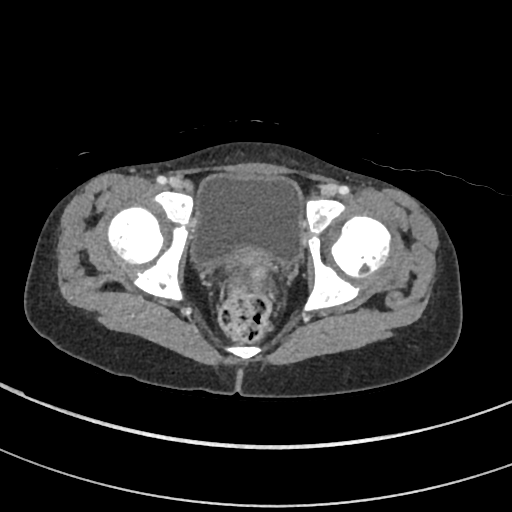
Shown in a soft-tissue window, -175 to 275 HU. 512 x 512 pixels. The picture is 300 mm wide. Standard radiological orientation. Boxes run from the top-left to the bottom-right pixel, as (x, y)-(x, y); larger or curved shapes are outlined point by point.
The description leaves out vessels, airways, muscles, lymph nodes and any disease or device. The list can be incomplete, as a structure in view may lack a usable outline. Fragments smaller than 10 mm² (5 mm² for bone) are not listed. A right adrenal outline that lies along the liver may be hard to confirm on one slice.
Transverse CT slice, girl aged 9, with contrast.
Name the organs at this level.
Right femoral head, urinary bladder, rectum and left femoral head.
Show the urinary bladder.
Outline (213, 173) (284, 176) (296, 182) (303, 195) (302, 247) (297, 263) (285, 265) (254, 249) (240, 250) (205, 266) (192, 262) (198, 186) (202, 179).
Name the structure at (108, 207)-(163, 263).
Right femoral head.
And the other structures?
- Rectum: outline (256, 266) (263, 266) (267, 271) (263, 288) (272, 302) (272, 311) (265, 335) (258, 342) (247, 344) (241, 340) (230, 339) (224, 333) (218, 323) (218, 310) (227, 297) (227, 286) (231, 283) (243, 282) (250, 270)
- Left femoral head: outline (357, 216) (372, 218) (381, 223) (390, 238) (390, 253) (387, 261) (380, 268) (362, 277) (354, 277) (345, 272) (332, 254) (332, 246) (342, 226) (350, 218)
- Other bones: outline (162, 192) (184, 194) (192, 202) (191, 212) (185, 224) (187, 236) (177, 266) (177, 282) (181, 293) (179, 299) (154, 295) (139, 287) (135, 282) (139, 274) (152, 267) (160, 256) (169, 249) (172, 244) (174, 231) (180, 225) (167, 215) (164, 208) (156, 200) (156, 197); (230, 347)-(258, 357); (306, 200)-(343, 233); outline (313, 237) (316, 237) (319, 241) (319, 257) (321, 262) (333, 270) (341, 279) (357, 289) (357, 293) (353, 298) (343, 303) (328, 307) (316, 309) (306, 308) (315, 280) (314, 262) (309, 245) (309, 241)
- Skin surface: outline (241, 141) (290, 146) (341, 168) (378, 178) (410, 194) (436, 216) (455, 250) (461, 287) (461, 328) (454, 346) (444, 358) (409, 379) (366, 391) (320, 397) (244, 397) (169, 389) (114, 375) (65, 354) (35, 331) (24, 306) (26, 279) (44, 223) (63, 198) (88, 179) (113, 168) (169, 160) (210, 146)